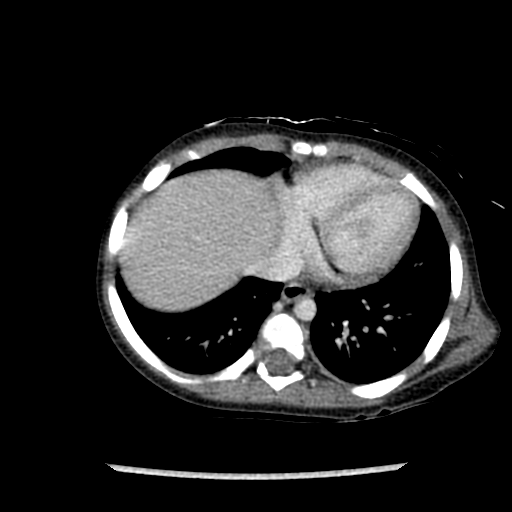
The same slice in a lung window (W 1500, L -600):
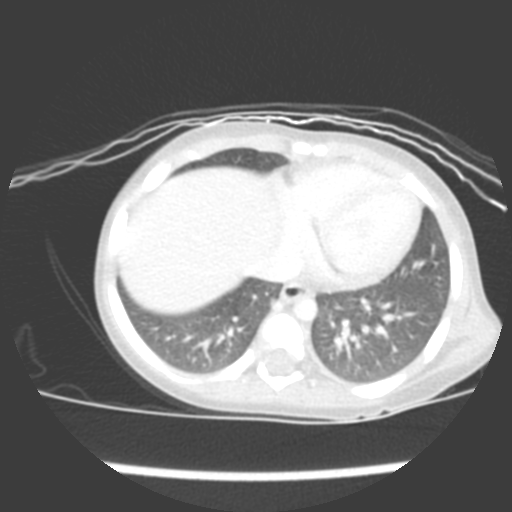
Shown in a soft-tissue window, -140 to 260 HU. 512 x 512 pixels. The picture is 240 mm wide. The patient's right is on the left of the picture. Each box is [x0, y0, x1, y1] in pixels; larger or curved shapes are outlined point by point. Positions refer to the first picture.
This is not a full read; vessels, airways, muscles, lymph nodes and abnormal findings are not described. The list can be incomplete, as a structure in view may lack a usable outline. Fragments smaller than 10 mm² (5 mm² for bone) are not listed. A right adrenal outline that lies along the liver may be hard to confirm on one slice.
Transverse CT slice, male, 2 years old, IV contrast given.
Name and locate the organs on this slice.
- Spinal canal: outline 276,349 285,350 291,356 292,367 287,373 275,374 268,369 266,362 267,357 273,350
- Right lung: outline 250,277 280,284 279,296 270,301 269,310 251,342 234,361 201,373 180,369 152,350 132,324 117,287 120,282 133,301 145,310 177,315 209,304 with a hole 229,327 234,329 234,334 217,344 217,335 with a hole 207,337 211,340 209,360 197,345; outline 229,148 252,148 260,152 276,152 284,156 288,161 284,165 267,173 258,173 249,169 223,165 217,167 200,167 197,169 190,169 182,173 176,173 177,169 189,162 201,160 216,152 227,150
- Left lung: outline 424,207 435,216 449,256 449,292 439,321 419,353 397,371 370,381 345,379 322,362 312,344 312,323 318,314 316,296 366,288 386,277 410,249 with a hole 385,313 401,315 402,318 386,323 381,318 with a hole 343,319 350,321 350,330 360,337 362,346 357,350 352,343 350,345 350,359 344,350 337,354 333,343 with a hole 378,324 388,332 387,338 373,332
- Heart: outline 332,162 371,168 408,190 419,205 417,224 407,247 386,273 368,283 341,286 318,280 298,261 286,236 284,203 291,181 305,168
- Esophagus: outline 294,282 306,284 310,288 311,292 305,298 290,303 285,303 280,298 281,292 286,285
- Liver: outline 218,169 245,172 261,179 272,189 280,212 280,233 276,244 261,261 245,269 230,287 209,301 175,311 154,309 141,303 128,288 121,265 122,247 132,217 143,201 167,182 186,174
- Skeleton: outline 121,208 124,208 124,211 127,215 126,228 122,236 123,243 121,248 112,253 109,250 108,246 110,231 114,220; outline 111,286 117,294 125,314 134,331 156,358 160,365 171,374 186,380 190,380 189,382 179,382 173,380 164,371 157,369 147,362 135,350 123,334 114,317 109,301 109,288; [143, 164, 169, 190]; [189, 152, 197, 159]; [219, 350, 254, 380]; outline 260,363 264,365 267,374 271,377 290,376 295,372 299,373 302,377 298,380 285,385 279,390 276,390 258,373 257,370; outline 278,314 285,314 289,316 299,326 303,338 301,343 303,347 303,355 301,358 297,358 283,347 273,347 264,336 263,331 265,325 271,318; [293, 142, 326, 155]; outline 399,375 402,376 402,380 395,387 383,395 373,398 367,398 362,397 353,391 358,387 366,386; [400, 173, 434, 205]; outline 446,319 449,326 445,338 433,357 429,360 426,360 425,350 428,342 436,329; outline 452,245 454,245 459,252 462,264 462,281 460,294 457,297 453,294 451,282 450,250
- Outer skin contour: outline 221,121 269,122 368,136 405,150 429,167 455,199 471,235 483,292 497,325 495,342 486,359 462,379 423,403 351,421 209,409 168,393 134,368 112,340 98,304 96,268 106,219 128,182 158,151 190,130